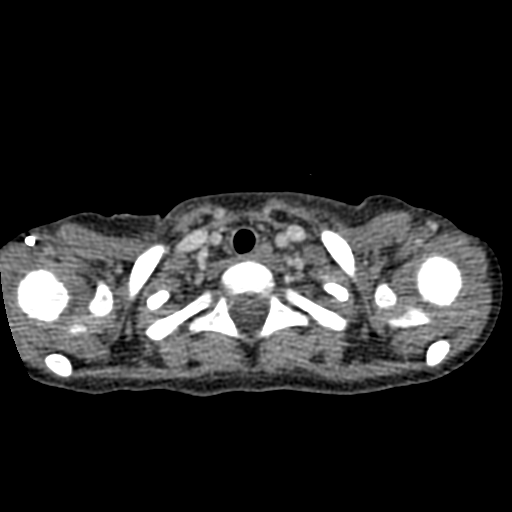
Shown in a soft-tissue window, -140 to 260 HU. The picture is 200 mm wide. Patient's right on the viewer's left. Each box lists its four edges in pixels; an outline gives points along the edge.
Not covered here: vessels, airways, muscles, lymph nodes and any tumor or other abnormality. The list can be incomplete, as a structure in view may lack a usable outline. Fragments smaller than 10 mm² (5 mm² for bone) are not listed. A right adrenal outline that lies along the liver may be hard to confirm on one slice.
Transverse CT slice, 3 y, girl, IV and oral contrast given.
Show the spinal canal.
Outline (244, 299) (258, 300) (264, 306) (264, 317) (256, 327) (243, 327) (238, 323) (233, 315) (232, 311) (234, 306) (239, 301).
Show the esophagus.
At left=251, top=241, right=273, bottom=259.
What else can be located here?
Bones: outline (40, 269) (48, 271) (61, 282) (68, 296) (65, 306) (57, 317) (50, 321) (30, 317) (18, 304) (18, 287) (20, 282) (29, 272); left=45, top=354, right=70, bottom=376; left=89, top=283, right=112, bottom=316; outline (154, 247) (159, 247) (163, 250) (159, 260) (146, 280) (133, 293) (131, 291) (130, 281) (135, 261) (141, 255); left=147, top=289, right=168, bottom=310; outline (206, 293) (210, 295) (209, 302) (206, 307) (182, 321) (161, 339) (156, 340) (149, 336) (147, 331) (157, 320) (165, 318) (174, 312) (181, 310); outline (221, 298) (223, 298) (225, 306) (227, 308) (227, 313) (234, 324) (236, 331) (235, 334) (230, 335) (218, 331) (205, 329) (201, 329) (198, 331) (190, 329) (190, 325) (195, 320) (211, 313); outline (247, 261) (257, 263) (265, 267) (271, 274) (270, 281) (272, 284) (257, 292) (234, 292) (231, 288) (228, 287) (223, 281) (223, 275) (232, 266); outline (274, 297) (292, 311) (304, 316) (307, 320) (307, 323) (288, 325) (284, 328) (275, 329) (268, 334) (262, 333) (264, 324) (271, 307) (272, 298); outline (289, 290) (336, 314) (344, 321) (342, 328) (336, 330) (330, 327) (323, 326) (309, 312) (302, 309) (288, 299) (287, 293); outline (324, 232) (332, 232) (336, 234) (343, 239) (349, 246) (353, 257) (353, 270) (351, 273) (348, 273) (337, 262) (324, 245) (322, 239) (322, 235); left=325, top=282, right=348, bottom=301; left=375, top=285, right=395, bottom=307; left=390, top=309, right=428, bottom=326; outline (435, 256) (445, 258) (455, 264) (461, 278) (461, 286) (454, 299) (449, 304) (439, 305) (428, 299) (424, 299) (419, 291) (417, 278) (418, 272) (427, 259); left=427, top=341, right=449, bottom=365
Skin surface: outline (268, 190) (303, 192) (345, 201) (389, 196) (430, 210) (482, 240) (491, 249) (501, 272) (499, 312) (484, 344) (462, 365) (436, 379) (355, 395) (300, 391) (219, 395) (188, 395) (172, 391) (82, 393) (49, 385) (30, 372) (1, 311) (5, 306) (0, 276) (2, 242) (74, 214) (150, 214) (198, 196)